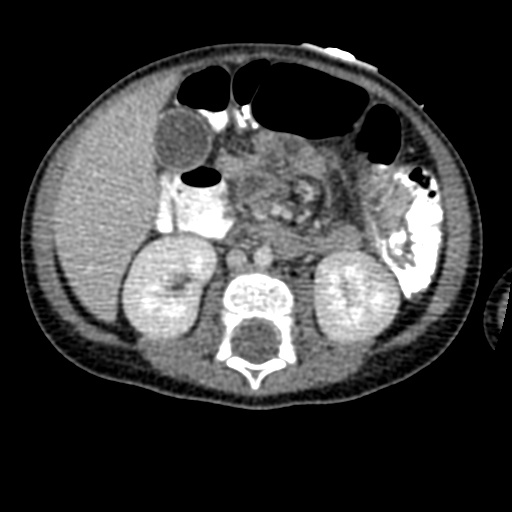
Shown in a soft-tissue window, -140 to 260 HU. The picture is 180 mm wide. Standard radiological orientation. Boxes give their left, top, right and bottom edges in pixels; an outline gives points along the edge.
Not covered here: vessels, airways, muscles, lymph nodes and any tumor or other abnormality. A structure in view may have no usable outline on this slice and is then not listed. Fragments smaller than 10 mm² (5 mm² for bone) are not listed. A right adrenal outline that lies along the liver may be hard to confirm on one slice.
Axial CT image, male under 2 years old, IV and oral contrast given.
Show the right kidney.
Outline (172, 233) (194, 234) (212, 244) (217, 252) (217, 264) (203, 286) (193, 326) (180, 337) (154, 339) (141, 335) (127, 321) (122, 310) (122, 289) (140, 249) (151, 240).
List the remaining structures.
Liver: outline (176, 72) (181, 72) (179, 80) (148, 132) (148, 147) (158, 174) (152, 229) (134, 252) (121, 278) (116, 320) (113, 324) (106, 324) (92, 315) (76, 297) (56, 254) (53, 218) (60, 178) (74, 144) (104, 111) (134, 90)
Gallbladder: outline (172, 107) (186, 108) (195, 112) (207, 124) (212, 135) (211, 149) (206, 158) (196, 165) (183, 169) (170, 169) (160, 164) (152, 154) (150, 146) (150, 132) (153, 124) (163, 110)
Large bowel: outline (201, 164) (216, 166) (227, 181) (229, 199) (235, 213) (235, 222) (230, 231) (219, 241) (210, 241) (192, 232) (156, 231) (154, 213) (161, 172) (182, 171); outline (256, 56) (294, 60) (356, 82) (386, 100) (402, 117) (410, 160) (430, 170) (443, 201) (437, 271) (431, 287) (417, 302) (411, 303) (405, 297) (395, 275) (373, 250) (359, 204) (362, 198) (371, 201) (377, 221) (390, 233) (401, 225) (413, 197) (403, 183) (370, 176) (354, 150) (341, 139) (308, 140) (267, 129) (236, 134) (231, 125) (216, 135) (197, 111) (172, 102) (182, 78) (196, 68) (209, 62) (220, 62) (234, 69)
Small bowel: outline (259, 131) (275, 132) (309, 142) (327, 167) (326, 174) (318, 181) (306, 176) (291, 177) (284, 197) (272, 204) (267, 212) (243, 202) (214, 162) (220, 149) (248, 160) (254, 150) (251, 137); outline (270, 221) (277, 221) (285, 228) (294, 232) (310, 235) (329, 232) (348, 222) (359, 230) (363, 239) (363, 245) (358, 249) (335, 249) (325, 252) (312, 252) (284, 260) (277, 256) (274, 246) (265, 240) (256, 225) (257, 222); outline (362, 170) (375, 181) (399, 183) (410, 193) (409, 202) (395, 228) (390, 230) (386, 229) (378, 219) (376, 203) (369, 197) (360, 195) (359, 174)
Duodenum: left=225, top=222, right=260, bottom=248
Left kidney: outline (334, 251) (367, 254) (390, 271) (399, 288) (400, 304) (394, 319) (380, 333) (367, 340) (355, 343) (336, 341) (327, 337) (318, 324) (313, 303) (314, 275) (319, 261)
Bone: outline (252, 273) (275, 278) (289, 290) (292, 305) (287, 315) (291, 319) (289, 336) (295, 356) (292, 363) (287, 361) (282, 368) (267, 373) (255, 389) (243, 373) (230, 367) (224, 359) (216, 357) (226, 335) (223, 319) (223, 313) (228, 310) (223, 302) (225, 292) (238, 276) with a hole (252, 316) (271, 320) (281, 332) (279, 356) (262, 364) (251, 364) (239, 357) (230, 356) (229, 337) (232, 329) (243, 318)
Body surface (skin): outline (222, 44) (296, 45) (324, 57) (375, 69) (427, 113) (461, 158) (477, 198) (487, 275) (465, 328) (437, 358) (411, 376) (373, 393) (341, 402) (272, 409) (230, 407) (164, 395) (90, 373) (66, 358) (37, 322) (22, 275) (20, 227) (30, 184) (44, 155) (83, 108) (127, 74) (167, 56)